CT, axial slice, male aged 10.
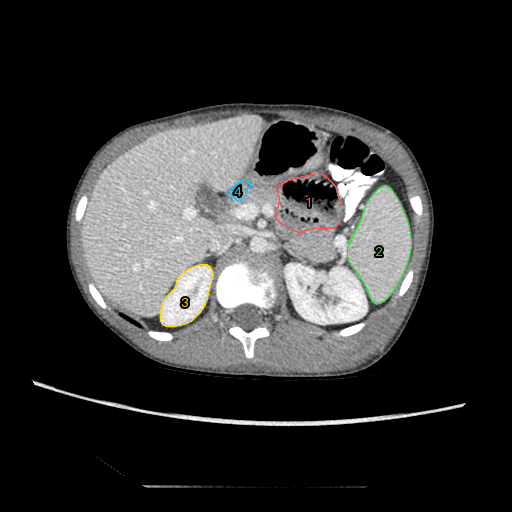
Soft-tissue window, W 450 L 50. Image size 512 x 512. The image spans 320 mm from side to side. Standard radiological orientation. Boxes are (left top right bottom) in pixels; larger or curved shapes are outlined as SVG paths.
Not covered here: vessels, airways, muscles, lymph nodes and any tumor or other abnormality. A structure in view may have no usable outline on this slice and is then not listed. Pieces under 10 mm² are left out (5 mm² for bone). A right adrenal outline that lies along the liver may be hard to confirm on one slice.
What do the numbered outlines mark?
1: small intestine
2: spleen
3: right kidney
4: duodenum
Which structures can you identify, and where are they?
| Organ or tissue | Where |
|---|---|
| Liver | outline M247 114L260 116L262 124L243 174L224 189L202 181L195 190L193 201L196 211L213 222L204 254L174 277L155 313L143 315L111 302L90 275L82 245L84 214L103 170L130 147L166 130Z; 80.7 cm² |
| Right kidney | (160 264 213 326); 8.6 cm² |
| Gallbladder | (195 184 222 218); 2.7 cm² |
| Duodenum | outline M242 179H245L250 183V186L247 189L244 197L240 201H238L229 194L228 191Z; 1.2 cm² |
| Spinal canal | (234 304 262 330) |
| Stomach | outline M279 118L297 120L315 129L321 138L323 161L311 171L272 183L260 184L250 181L245 174L260 134L268 123Z; 14.7 cm² |
| Pancreas | (245 187 276 204); outline M280 227L299 235L311 231L329 230L331 235V247L334 252V255L330 259L321 261L313 260L302 255L293 247Z; 6.2 cm² |
| Small intestine | outline M314 173L323 174L335 185L341 204V219L333 228H313L297 232L280 223L275 217L279 201L276 187L292 178Z; 12.5 cm² |
| Left kidney | outline M288 262H299L325 273L337 265L348 268L358 279L367 299L366 315L356 321L328 325L304 319L295 309L286 287L283 267Z; 16.0 cm² |
| Large intestine | outline M339 133L352 134L361 138L386 164L384 175L368 190L359 202L354 214L344 223L342 222L344 203L338 185L329 176L326 168L325 140Z; 12.6 cm² |
| Spleen | outline M383 185L393 191L403 209L409 225L411 249L396 287L384 301L376 304L349 262L347 247L367 201Z; 19.8 cm² |
| Bones | (76 196 87 220); (89 284 106 308); (149 331 172 341); (216 262 274 308); outline M236 326L241 328L246 333H249L258 327H264L269 333L268 335L264 337H259L255 340L253 344V356L250 358L246 357L243 344L229 332L230 328Z; (339 323 363 336); (399 271 412 295); (410 196 422 215) |
| Skin surface | outline M231 103L306 104L348 112L393 133L417 161L429 190L433 211L429 262L421 291L403 330L391 347L369 367L332 379H278L179 371L135 350L84 299L68 259L66 225L72 196L93 156L111 138L135 124Z |